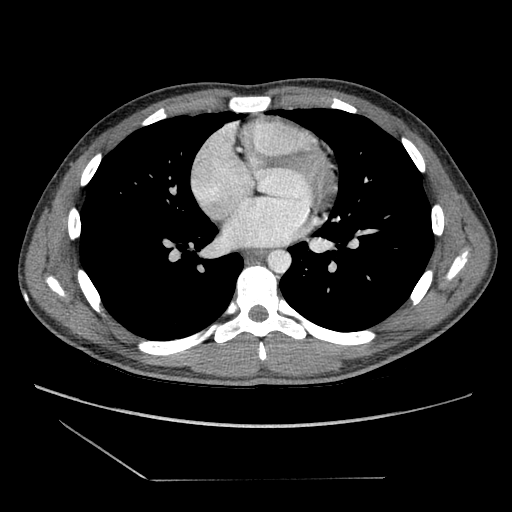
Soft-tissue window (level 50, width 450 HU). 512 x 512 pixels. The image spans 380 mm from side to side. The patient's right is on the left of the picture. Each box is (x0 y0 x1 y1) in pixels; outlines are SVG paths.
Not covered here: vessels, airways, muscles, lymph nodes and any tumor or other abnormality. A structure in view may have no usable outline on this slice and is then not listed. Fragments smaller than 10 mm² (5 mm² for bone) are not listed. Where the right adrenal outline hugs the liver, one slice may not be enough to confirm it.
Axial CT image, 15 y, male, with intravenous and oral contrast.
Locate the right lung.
Outline M220 112H232L238 117L226 121L205 138L189 170V188L193 198L217 232L198 250L192 241L185 248L204 260L237 253L243 266L227 306L208 325L183 337L149 339L134 333L110 313L80 260V213L86 200V190L104 157L133 132L177 116L193 118Z with a hole M174 183L178 185L175 196L167 190Z with a hole M163 237L174 241L182 252V258L177 262L167 260L168 250L161 244Z with a hole M197 263H202L206 269L202 274L195 268Z.
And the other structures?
Vertebral canal: outline M254 305H261L266 309L267 316L263 321H254L250 318L248 311Z
Left lung: outline M313 108L363 116L394 138L419 172L429 203L433 248L422 273L407 298L394 311L373 325L355 331H338L311 321L286 300L280 289V280L292 265L291 246L303 242L316 254L338 250V241L317 233L328 221L338 224L341 219L338 214L331 215L340 180L334 150L311 129L277 112Z with a hole M366 227H377L380 231L361 236L360 245L354 250L347 248L345 244L352 234Z with a hole M331 259L338 264L332 274L327 270Z
Heart: outline M261 115L289 120L327 145L338 172L335 196L322 223L298 241L282 247H217L219 228L202 209L192 191L190 178L194 160L207 139L226 124Z
Esophagus: outline M252 247L264 248V257L261 259L246 258V250Z
Bone: (47 277 63 295); outline M73 209L78 213L80 229L79 234L71 238L68 231V217Z; outline M80 270L88 277L99 296L98 311L92 307L82 291L78 281V272Z; outline M98 154L100 155V160L95 171L90 179L85 184L82 185L80 182L85 167Z; outline M258 265L275 277V294L278 300H283L308 322L335 332L368 331L373 337L362 344H335L315 337L304 328L305 336L301 339L279 330H272L261 336L242 331L219 343L214 339V329L198 343L181 352L156 355L141 350L140 344L148 341L167 342L191 336L198 340L212 326L218 327L233 320L240 313L236 301L238 279L245 269Z with a hole M256 304L262 305L269 314L262 322L248 317L250 308Z with a hole M278 309L302 319L304 324L301 326L280 316L276 311Z; (143 108 165 124); (229 303 235 312); outline M238 97H268L269 102L266 107L260 111H235L230 106V102L233 98Z; (259 343 266 359); outline M334 98L349 104L355 108V111L351 112L337 107H333L332 104Z; outline M403 138L411 142L420 153L425 165L423 171H421L418 168L410 156L402 142Z; outline M427 271L431 272L432 275L430 284L423 297L415 304L411 297V294L420 278Z; outline M437 205L441 208L444 217V225L442 232L440 234L435 233L432 229V209L434 206Z; outline M464 252H467L465 256V263L453 277L449 278L447 276L454 260L458 257L461 259L462 254Z
Body surface (skin): outline M292 78H330L375 90L416 116L449 153L489 221L497 250L489 282L455 323L413 351L346 379L295 387L287 384L210 387L158 381L120 371L71 346L34 315L22 295L18 279L24 236L51 178L76 143L97 122L124 104L169 86L195 82L263 84Z